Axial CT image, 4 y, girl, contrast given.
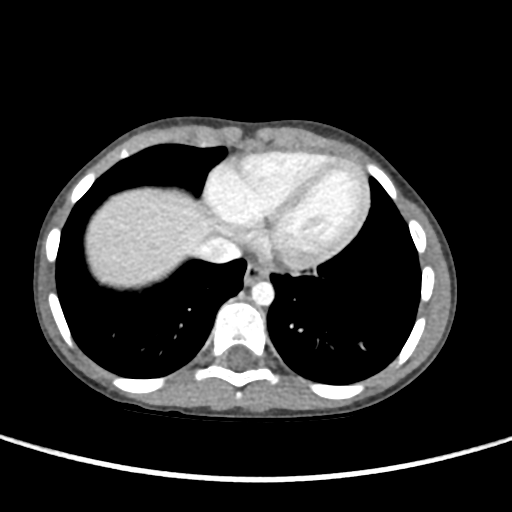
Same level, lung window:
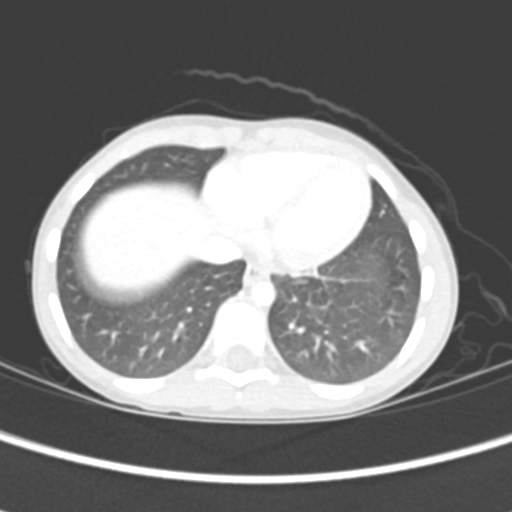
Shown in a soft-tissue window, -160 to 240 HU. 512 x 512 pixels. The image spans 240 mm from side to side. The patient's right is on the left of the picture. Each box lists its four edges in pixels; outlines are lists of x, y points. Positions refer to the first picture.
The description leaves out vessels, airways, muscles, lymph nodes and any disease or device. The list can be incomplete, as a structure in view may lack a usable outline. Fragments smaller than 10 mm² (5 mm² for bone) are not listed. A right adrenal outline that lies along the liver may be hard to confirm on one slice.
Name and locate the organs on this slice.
Right lung: outline (169, 145) (200, 150) (222, 148) (225, 151) (207, 170) (197, 191) (183, 183) (152, 182) (135, 183) (107, 193) (89, 212) (79, 233) (83, 273) (107, 298) (128, 300) (141, 298) (163, 286) (191, 262) (227, 264) (237, 261) (239, 290) (220, 303) (205, 340) (190, 359) (164, 375) (128, 377) (95, 361) (74, 338) (58, 294) (56, 261) (62, 231) (77, 202) (94, 183) (119, 162) (149, 148) with a hole (180, 321) (184, 328) (173, 341) (171, 337)
Liver: outline (142, 188) (170, 188) (185, 192) (200, 203) (214, 233) (193, 255) (163, 278) (138, 288) (111, 287) (99, 281) (90, 269) (85, 245) (87, 229) (93, 216) (108, 200)
Heart: outline (266, 151) (326, 154) (345, 158) (362, 168) (369, 191) (365, 219) (355, 236) (324, 261) (304, 268) (269, 264) (222, 236) (208, 219) (203, 192) (211, 171) (231, 157)
Spinal canal: left=228, top=348, right=250, bottom=370
Esophagus: left=245, top=262, right=264, bottom=285
Left lung: outline (372, 180) (393, 203) (417, 254) (419, 298) (413, 323) (395, 356) (374, 373) (348, 383) (311, 379) (284, 360) (270, 335) (268, 313) (277, 293) (272, 276) (311, 276) (327, 280) (318, 269) (347, 248) (360, 233) (372, 207) with a hole (291, 321) (297, 327) (303, 326) (304, 331) (299, 334) (290, 330) (287, 325) with a hole (359, 339) (365, 341) (367, 352) (355, 345)
Bones: left=46, top=229, right=59, bottom=260; outline (51, 294) (53, 294) (57, 298) (69, 331) (69, 339) (71, 344) (69, 344) (64, 339) (54, 319) (49, 304) (49, 296); left=71, top=174, right=93, bottom=202; left=114, top=379, right=162, bottom=393; outline (211, 366) (219, 366) (236, 373) (242, 373) (248, 370) (267, 369) (277, 380) (273, 383) (268, 379) (255, 379) (243, 385) (237, 386) (220, 377) (215, 376) (197, 379) (196, 374) (198, 371) (207, 369); left=214, top=303, right=265, bottom=355; left=311, top=384, right=362, bottom=399; left=368, top=165, right=395, bottom=197; outline (421, 318) (424, 320) (423, 331) (410, 355) (403, 362) (399, 363) (402, 349) (410, 336) (416, 322); left=409, top=220, right=426, bottom=252; left=421, top=267, right=434, bottom=300
Skin surface: outline (181, 116) (250, 122) (309, 120) (328, 124) (370, 145) (401, 175) (437, 221) (451, 253) (456, 279) (455, 311) (449, 332) (436, 356) (418, 376) (381, 401) (348, 415) (298, 421) (242, 422) (196, 419) (151, 411) (112, 399) (85, 383) (61, 361) (42, 331) (34, 301) (34, 261) (44, 220) (66, 185) (111, 143) (144, 124)